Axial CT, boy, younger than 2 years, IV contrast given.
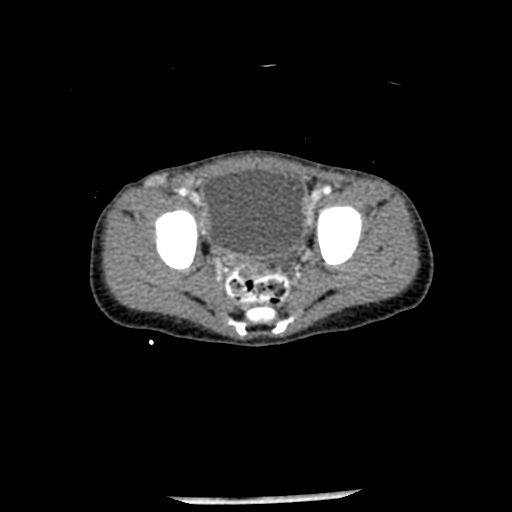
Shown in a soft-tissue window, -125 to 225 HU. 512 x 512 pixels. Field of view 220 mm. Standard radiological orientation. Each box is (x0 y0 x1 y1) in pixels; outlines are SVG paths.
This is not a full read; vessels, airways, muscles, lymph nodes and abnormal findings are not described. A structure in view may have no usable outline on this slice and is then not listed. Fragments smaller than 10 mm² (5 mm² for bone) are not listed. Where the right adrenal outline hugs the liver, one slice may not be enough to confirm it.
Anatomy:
- Bladder: outline M252 166L284 170L299 176L305 183L307 228L303 241L289 255L265 260L246 259L219 253L209 244L203 222L201 183L212 174Z; area 16.3 cm²
- Rectum: outline M242 261L271 262L282 268L289 275L291 289L287 301L281 309L269 305L243 307L231 300L225 288V273L230 266Z; area 5.0 cm²
- Bone: outline M178 210L190 214L196 226V246L193 259L186 268L182 269L171 267L163 260L158 252L156 241V221L164 214Z; (229 320 245 335); (247 307 274 320); (273 318 292 333); outline M346 206L354 209L360 217L361 224L357 244L351 255L345 261L338 264H329L322 256L318 241V221L320 214L328 208Z
- Body surface (skin): outline M240 150L291 154L367 172L396 186L419 213L431 246L433 271L422 298L412 307L374 323L259 347L185 339L128 327L111 319L96 302L90 285L92 236L106 205L125 186L143 176Z